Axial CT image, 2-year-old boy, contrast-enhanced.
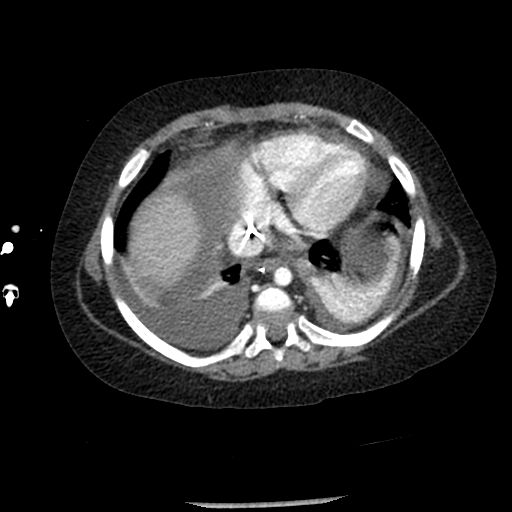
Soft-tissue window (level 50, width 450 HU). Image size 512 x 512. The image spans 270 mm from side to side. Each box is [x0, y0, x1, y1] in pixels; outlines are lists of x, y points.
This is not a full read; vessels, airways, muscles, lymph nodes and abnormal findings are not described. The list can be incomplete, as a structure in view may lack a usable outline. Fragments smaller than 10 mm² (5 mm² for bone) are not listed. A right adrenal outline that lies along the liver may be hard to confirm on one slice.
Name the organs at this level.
Vertebral canal, right lung, left lung, heart, esophagus and liver.
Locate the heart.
Outline 294,128 325,132 359,147 371,162 365,190 341,225 313,243 268,237 247,238 240,233 230,193 236,159 249,143 260,136.
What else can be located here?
- Vertebral canal: [267, 320, 287, 341]
- Right lung: outline 186,140 190,142 192,148 189,156 142,205 132,222 127,251 125,253 119,252 114,245 114,220 124,194 155,152 171,144
- Left lung: [378, 179, 409, 223]
- Esophagus: [255, 260, 276, 274]
- Liver: outline 166,196 181,198 199,225 198,240 188,262 176,275 168,279 141,273 128,262 132,227 136,217 144,206 156,198
- Bone: [101, 217, 112, 263]; outline 117,300 123,302 141,323 154,335 168,345 192,358 203,359 223,353 230,347 246,325 250,326 251,333 238,353 234,353 206,365 186,365 164,355 142,339 123,316; outline 141,150 144,150 147,154 143,163 137,173 129,182 121,186 119,184 119,180 124,168; outline 291,323 294,326 298,340 309,345 309,348 307,350 304,350 295,343 292,343 286,348 287,352 280,360 276,359 274,352 270,348 263,348 251,356 246,355 246,350 256,339 258,325 264,328 265,338 270,345 273,348 278,349 281,348 286,342 288,338 287,327; [257, 288, 289, 310]; outline 301,316 308,322 319,328 341,335 359,333 369,329 388,317 391,317 391,319 379,333 365,343 356,346 332,346 313,342 299,325 299,318; [346, 120, 372, 141]; outline 391,156 397,158 410,173 414,185 413,193 410,193 406,190 392,169 389,162; [410, 219, 424, 273]
- Body surface (skin): outline 283,68 322,68 366,78 395,95 426,126 443,152 493,251 495,284 480,324 469,340 453,354 398,383 308,405 257,409 195,407 140,397 112,387 93,374 69,345 58,321 51,293 53,239 82,160 106,123 123,106 145,92 180,80